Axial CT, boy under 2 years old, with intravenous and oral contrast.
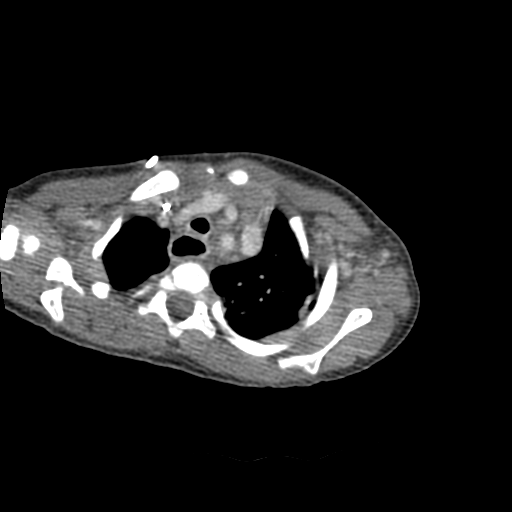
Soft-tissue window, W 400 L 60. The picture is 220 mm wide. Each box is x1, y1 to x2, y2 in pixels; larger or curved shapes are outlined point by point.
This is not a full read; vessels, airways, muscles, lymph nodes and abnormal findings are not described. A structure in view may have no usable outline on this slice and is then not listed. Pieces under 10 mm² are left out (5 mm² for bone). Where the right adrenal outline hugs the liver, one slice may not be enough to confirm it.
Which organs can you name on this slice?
Right lung, spinal canal, esophagus and left lung.
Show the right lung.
Outline [134, 217, 147, 218, 159, 228, 167, 230, 169, 235, 166, 247, 168, 262, 162, 270, 151, 274, 137, 285, 120, 290, 110, 282, 103, 255, 106, 247, 123, 225].
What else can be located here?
- Spinal canal: outline [180, 292, 189, 295, 192, 302, 191, 313, 184, 319, 180, 319, 170, 314, 167, 309, 168, 299, 172, 295]
- Esophagus: outline [182, 234, 188, 234, 202, 240, 205, 243, 206, 251, 203, 254, 197, 256, 173, 256, 170, 253, 171, 243, 173, 239]
- Left lung: outline [275, 211, 287, 221, 301, 257, 311, 272, 313, 290, 304, 298, 289, 326, 260, 337, 246, 337, 231, 326, 224, 300, 214, 289, 210, 277, 216, 268, 241, 262, 262, 250]
- Skeleton: x1=0 y1=224 x2=19 y2=260; x1=23 y1=235 x2=39 y2=254; outline [57, 287, 60, 287, 62, 289, 60, 299, 63, 312, 63, 317, 58, 321, 52, 317, 40, 299, 40, 296, 43, 292]; outline [57, 257, 63, 258, 69, 264, 71, 268, 72, 278, 81, 288, 83, 293, 80, 293, 71, 286, 66, 285, 61, 281, 52, 279, 48, 280, 46, 278, 47, 270, 51, 262, 54, 258]; outline [117, 218, 121, 219, 118, 230, 109, 239, 100, 254, 96, 258, 94, 258, 92, 256, 94, 244, 106, 233]; x1=92 y1=282 x2=109 y2=298; outline [165, 170, 171, 171, 177, 177, 178, 184, 176, 188, 141, 200, 131, 199, 133, 192, 140, 185, 161, 171]; outline [188, 262, 198, 264, 202, 268, 207, 275, 208, 284, 197, 293, 180, 288, 165, 289, 167, 315, 175, 325, 182, 322, 193, 313, 196, 301, 201, 300, 207, 308, 207, 315, 213, 327, 214, 334, 211, 337, 196, 328, 185, 328, 179, 335, 174, 336, 170, 332, 168, 324, 157, 313, 149, 311, 141, 314, 138, 311, 141, 306, 146, 307, 152, 298, 163, 289, 160, 281, 166, 274, 169, 274, 179, 265]; outline [216, 301, 220, 303, 222, 317, 226, 325, 238, 336, 264, 345, 286, 344, 287, 346, 284, 349, 264, 356, 256, 356, 240, 349, 230, 341, 229, 338, 232, 338, 233, 336, 215, 318, 212, 312, 212, 306]; x1=229 y1=170 x2=247 y2=184; outline [356, 308, 369, 309, 372, 314, 370, 320, 348, 332, 339, 339, 322, 356, 318, 368, 314, 373, 311, 373, 303, 366, 295, 364, 284, 368, 280, 366, 279, 360, 281, 359, 293, 356, 313, 354, 326, 346, 340, 330, 350, 312]; x1=290 y1=217 x2=308 y2=256; outline [332, 263, 335, 263, 336, 265, 336, 284, 332, 301, 329, 307, 318, 320, 306, 326, 306, 321, 317, 303, 324, 279]
- Outer skin contour: outline [228, 152, 272, 156, 321, 174, 354, 194, 397, 235, 409, 255, 419, 303, 411, 328, 393, 350, 364, 369, 336, 379, 309, 385, 237, 385, 74, 343, 7, 307, 0, 282, 0, 229, 6, 201, 14, 188, 49, 172, 137, 161, 150, 168, 169, 156]